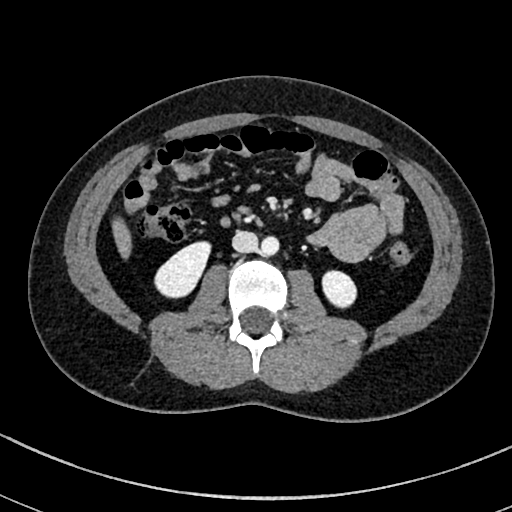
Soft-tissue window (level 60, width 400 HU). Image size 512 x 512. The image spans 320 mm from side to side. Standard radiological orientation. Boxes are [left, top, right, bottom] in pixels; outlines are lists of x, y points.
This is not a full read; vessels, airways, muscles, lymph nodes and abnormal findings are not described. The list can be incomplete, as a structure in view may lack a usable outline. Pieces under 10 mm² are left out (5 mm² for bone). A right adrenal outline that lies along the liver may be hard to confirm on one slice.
Transverse CT slice, girl, 10 years old, with contrast.
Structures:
Liver at [110, 215, 131, 261]. The small bowel is at outline 247,124 310,134 316,145 310,153 309,169 304,174 298,174 296,163 299,155 291,151 272,149 243,157 221,148 213,153 210,171 202,176 180,181 172,166 166,164 156,175 157,185 149,193 149,201 132,214 126,213 122,187 140,172 142,160 158,146 181,136 237,133 241,126; [209, 194, 231, 207]; outline 368,149 383,153 400,179 394,193 405,201 403,226 398,235 387,233 383,241 360,261 347,262 336,258 325,245 316,247 309,244 305,237 319,229 334,212 369,202 379,207 378,200 368,194 364,185 355,181 341,179 342,191 334,202 306,195 303,189 312,174 314,161 322,151 350,166 359,152. Large bowel at [133, 201, 193, 243]; [388, 239, 413, 267]. Right kidney: [153, 240, 211, 298]. The left kidney is at [321, 270, 357, 309]. Bone at outline 252,261 264,262 274,267 283,277 287,288 285,302 280,309 274,312 261,305 251,305 244,308 237,316 241,331 254,340 267,335 274,323 277,323 281,330 280,339 262,351 257,371 253,368 250,350 230,337 230,328 234,321 229,295 230,278 238,265. Body surface (skin): outline 251,75 285,76 317,82 378,106 413,128 436,148 475,200 487,229 493,259 495,290 491,322 473,365 450,389 432,401 401,415 357,423 309,419 258,405 198,413 154,413 118,405 87,391 54,363 40,342 28,303 30,251 44,207 65,174 104,135 146,106 200,84.